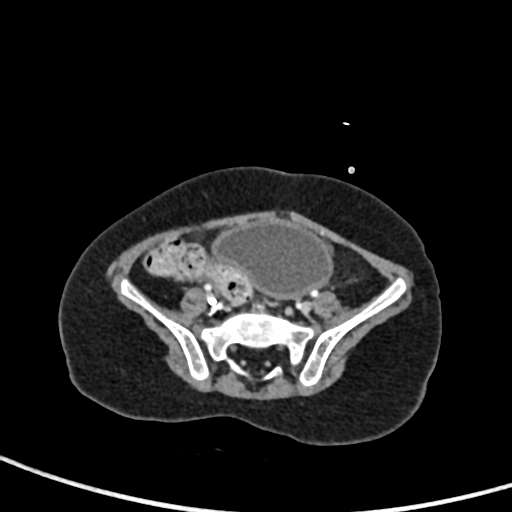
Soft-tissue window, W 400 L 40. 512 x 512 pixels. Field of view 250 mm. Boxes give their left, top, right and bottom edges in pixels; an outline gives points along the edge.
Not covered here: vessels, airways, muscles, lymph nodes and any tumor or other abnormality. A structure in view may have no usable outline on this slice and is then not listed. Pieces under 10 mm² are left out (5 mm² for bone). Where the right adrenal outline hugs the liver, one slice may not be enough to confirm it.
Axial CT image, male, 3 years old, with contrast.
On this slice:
- Large bowel: outline (172, 237) (198, 243) (216, 261) (241, 271) (251, 284) (252, 298) (244, 304) (232, 306) (218, 298) (215, 287) (211, 283) (185, 283) (151, 275) (142, 262) (145, 253) (153, 246)
- Bladder: outline (271, 218) (299, 224) (323, 243) (331, 258) (330, 275) (323, 285) (292, 299) (273, 297) (257, 289) (241, 269) (213, 256) (211, 246) (224, 232) (248, 222)
- Bone: outline (123, 280) (126, 280) (129, 285) (160, 314) (168, 320) (171, 320) (185, 328) (192, 334) (201, 351) (207, 368) (208, 374) (206, 377) (203, 379) (196, 379) (191, 374) (188, 360) (178, 339) (172, 331) (148, 309) (121, 292) (121, 283); outline (241, 314) (264, 314) (280, 318) (296, 326) (309, 328) (313, 334) (304, 343) (301, 357) (296, 363) (291, 360) (291, 351) (287, 343) (256, 346) (233, 342) (226, 346) (223, 359) (215, 359) (210, 353) (208, 343) (202, 338) (202, 331) (219, 327) (230, 318); left=228, top=360, right=243, bottom=373; left=266, top=367, right=281, bottom=378; outline (399, 278) (403, 280) (405, 284) (405, 289) (402, 293) (391, 303) (349, 329) (331, 349) (323, 364) (317, 381) (311, 385) (304, 385) (300, 380) (300, 375) (318, 338) (324, 332) (337, 327) (361, 313)
- Body surface (skin): outline (235, 166) (260, 166) (349, 180) (389, 205) (418, 234) (438, 283) (441, 339) (423, 400) (398, 429) (364, 443) (319, 446) (304, 444) (225, 417) (183, 422) (139, 420) (99, 405) (85, 396) (71, 380) (60, 340) (58, 313) (66, 280) (84, 250) (108, 226) (164, 190) (198, 174)